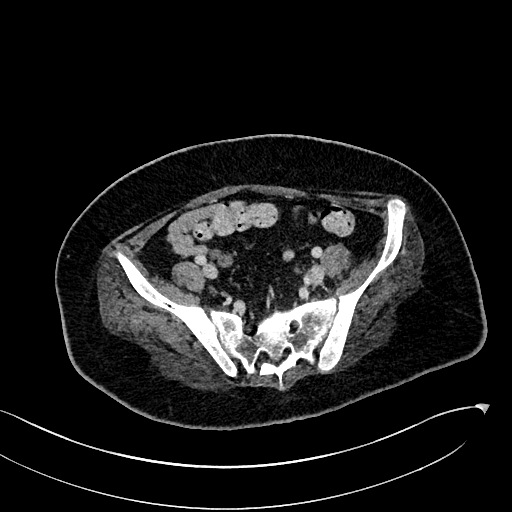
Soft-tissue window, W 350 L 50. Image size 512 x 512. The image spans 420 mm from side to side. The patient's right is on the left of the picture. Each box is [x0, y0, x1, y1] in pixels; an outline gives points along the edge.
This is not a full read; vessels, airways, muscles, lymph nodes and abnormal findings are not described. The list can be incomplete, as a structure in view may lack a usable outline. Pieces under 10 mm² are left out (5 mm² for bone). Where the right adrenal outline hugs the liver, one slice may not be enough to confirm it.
CT, axial slice, male aged 15, with contrast.
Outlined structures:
Small intestine: outline 219,202 220,203 211,216 196,221 191,226 190,232 194,243 197,245 204,244 231,252 234,256 233,264 229,267 222,268 205,254 195,254 183,258 174,253 166,240 166,228 168,225 186,211; [292, 199, 308, 222]. Large intestine at [192, 199, 279, 240]; outline 288,247 293,248 295,259 304,267 303,272 300,274 293,271 281,256 282,252; [307, 202, 355, 236]. Skeleton: outline 118,254 127,258 147,282 170,301 199,307 210,321 213,320 213,311 235,314 241,320 242,332 248,336 255,334 259,326 274,314 289,312 306,303 333,299 335,311 311,350 312,359 299,357 282,373 281,380 275,372 260,374 260,369 265,363 278,367 285,361 292,353 288,345 282,347 275,358 270,355 268,346 261,349 254,355 253,371 249,372 225,344 226,339 222,339 215,324 217,340 236,370 232,376 222,369 180,318 147,300 135,289 with a hole 292,319 299,325 290,336 287,331; outline 396,200 402,202 404,208 399,249 395,257 373,277 361,293 353,309 339,359 329,369 323,369 319,365 320,352 338,312 339,298 361,286 378,264 388,233 388,205. Outer skin contour at outline 262,134 296,134 358,146 406,165 437,190 457,222 479,283 487,331 475,354 316,417 218,431 191,429 150,419 113,399 76,370 64,340 55,271 64,238 78,216 104,189 147,162 197,144.